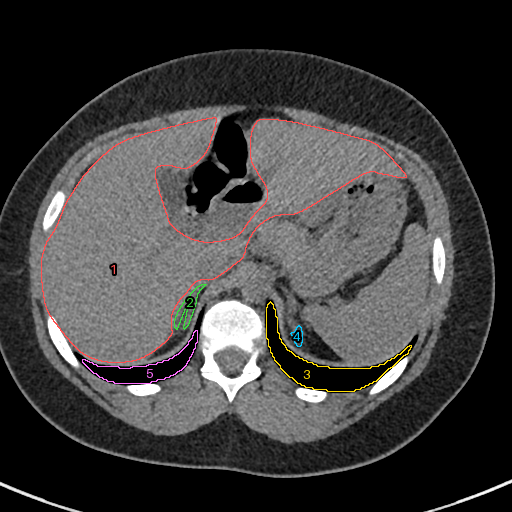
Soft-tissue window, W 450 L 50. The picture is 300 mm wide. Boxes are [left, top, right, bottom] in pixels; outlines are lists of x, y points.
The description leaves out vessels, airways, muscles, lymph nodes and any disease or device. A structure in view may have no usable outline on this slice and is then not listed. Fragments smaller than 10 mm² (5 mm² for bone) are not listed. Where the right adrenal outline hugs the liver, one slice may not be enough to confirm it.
Axial CT image, male aged 8.
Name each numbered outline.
1: liver
2: right adrenal gland
3: left lung
4: left kidney
5: right lung
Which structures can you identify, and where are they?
- Liver: outline 212,117 216,122 209,146 196,163 187,168 161,165 155,169 169,222 195,240 212,242 235,236 265,202 266,187 250,158 251,131 259,119 298,122 369,140 382,148 406,177 370,171 302,211 265,220 252,233 239,261 217,277 198,280 190,287 172,312 171,335 144,357 107,362 83,354 49,315 41,282 44,246 67,199 88,169 116,144 147,132
- Right lung: outline 195,330 197,330 197,342 186,365 175,374 150,383 114,383 112,381 107,381 93,373 82,362 82,359 85,359 98,366 118,366 120,368 155,364 167,360 177,354 188,343
- Gallbladder: [157, 167, 183, 218]
- Large intestine: outline 224,114 236,116 243,125 250,172 231,182 212,200 202,225 206,236 197,238 174,224 185,210 183,171 193,168 206,156 214,139 218,120
- Right adrenal gland: outline 201,284 206,284 197,294 196,303 188,325 184,329 183,328 187,310 186,307 176,329 174,327 174,319 177,311 190,293
- Duodenum: outline 250,177 254,177 263,188 264,197 262,201 234,233 219,238 212,236 207,231 205,223 215,200 234,183
- Spinal canal: [216, 348, 246, 374]
- Pancreas: outline 273,219 287,220 299,227 319,252 336,264 341,271 342,280 335,289 319,296 304,296 293,289 286,264 264,246 259,237 260,227
- Left lung: outline 270,301 275,309 279,337 286,348 296,356 318,366 369,368 383,364 407,346 411,345 411,347 407,354 376,381 360,389 327,391 305,387 289,377 270,352 266,338 266,307
- Left adrenal gland: outline 281,285 286,287 292,293 300,308 294,315 294,326 292,329 286,320 286,295 280,288
- Left kidney: [290, 325, 302, 346]
- Stomach: outline 364,176 387,176 400,181 406,193 405,216 399,236 389,252 373,265 346,275 341,266 318,245 318,240 332,225 333,219 331,217 313,227 302,222 299,216
- Spleen: outline 411,223 423,227 429,252 427,292 415,330 402,348 385,359 366,364 347,361 312,327 303,307 307,304 339,307 350,303 382,274 400,252 405,229
- Bones: outline 58,192 61,192 64,195 63,203 56,218 51,225 45,229 43,225 44,216 53,198; outline 51,316 56,321 61,333 65,338 77,362 76,366 71,364 60,353 53,342 48,329 48,319; [128, 384, 159, 396]; outline 225,301 236,301 252,309 259,317 262,326 261,334 251,341 252,351 257,350 255,364 260,373 242,385 231,401 224,389 218,383 204,377 201,370 205,362 202,350 206,339 202,332 205,315 214,305 with a hole 232,344 250,351 252,356 244,367 243,373 231,379 220,372 212,355 218,349; [296, 388, 325, 402]; outline 405,358 407,359 405,366 396,379 378,392 371,393 370,392 376,383 394,366; [433, 238, 445, 282]
- Skin surface: outline 232,48 271,48 315,54 355,66 399,86 416,98 448,135 485,216 493,254 495,295 491,324 479,360 462,388 419,435 390,455 361,467 306,477 266,477 223,469 157,465 110,455 73,440 50,424 26,399 1,362 0,211 1,203 21,172 69,118 113,84 174,58